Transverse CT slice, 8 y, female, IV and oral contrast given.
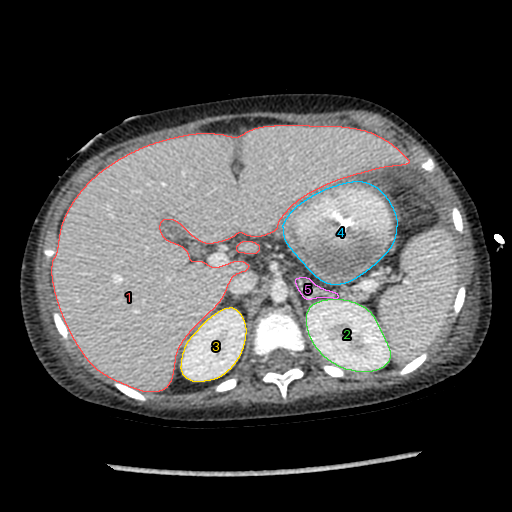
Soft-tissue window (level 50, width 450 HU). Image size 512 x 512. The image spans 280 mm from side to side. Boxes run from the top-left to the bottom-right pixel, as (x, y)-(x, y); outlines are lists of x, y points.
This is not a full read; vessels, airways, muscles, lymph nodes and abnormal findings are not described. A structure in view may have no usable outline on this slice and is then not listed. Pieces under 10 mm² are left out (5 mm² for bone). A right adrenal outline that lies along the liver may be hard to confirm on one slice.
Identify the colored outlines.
1: liver
2: left kidney
3: right kidney
4: stomach
5: left adrenal gland
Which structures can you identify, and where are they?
- Spinal canal: (266, 348)-(291, 372)
- Liver: outline (274, 125) (341, 126) (365, 130) (391, 143) (409, 162) (372, 169) (328, 183) (299, 199) (282, 216) (274, 231) (261, 236) (239, 232) (222, 241) (205, 243) (176, 221) (164, 219) (159, 226) (162, 235) (182, 246) (192, 261) (202, 261) (212, 267) (243, 261) (249, 266) (231, 278) (220, 301) (182, 341) (167, 387) (159, 391) (142, 391) (97, 370) (84, 356) (64, 321) (51, 275) (61, 225) (74, 199) (103, 169) (149, 144) (196, 133) (237, 137) (254, 128); (236, 241)-(259, 253); about 135.1 cm² on this slice
- Gallbladder: outline (166, 221) (170, 221) (176, 224) (190, 238) (203, 246) (206, 250) (205, 254) (201, 257) (197, 257) (192, 254) (184, 244) (168, 237) (162, 229); about 1.9 cm² on this slice
- Spleen: outline (436, 228) (446, 229) (455, 246) (458, 265) (455, 294) (435, 339) (419, 355) (401, 364) (394, 358) (380, 318) (379, 301) (387, 290) (405, 280) (401, 258) (409, 242); about 21.0 cm² on this slice
- Stomach: outline (352, 181) (369, 183) (386, 196) (396, 215) (396, 234) (388, 251) (369, 269) (348, 282) (330, 284) (316, 277) (292, 251) (284, 239) (282, 225) (289, 213) (307, 198) (326, 188); about 25.8 cm² on this slice
- Left adrenal gland: outline (299, 277) (309, 278) (321, 288) (337, 293) (338, 297) (317, 297) (311, 299) (304, 298) (298, 290) (295, 283) (295, 279); about 1.7 cm² on this slice
- Right kidney: outline (229, 307) (236, 309) (245, 323) (245, 340) (239, 357) (230, 369) (217, 378) (204, 381) (192, 381) (186, 378) (182, 374) (180, 366) (187, 341) (208, 318); about 10.3 cm² on this slice
- Left kidney: outline (327, 299) (349, 300) (371, 312) (390, 350) (389, 361) (383, 367) (372, 371) (345, 369) (328, 360) (315, 347) (308, 334) (306, 313) (312, 304); about 13.8 cm² on this slice
- Skeleton: (54, 314)-(67, 337); (116, 384)-(144, 400); (217, 379)-(235, 391); (255, 313)-(303, 354); outline (294, 368) (299, 369) (303, 374) (300, 378) (293, 379) (287, 384) (285, 397) (282, 396) (280, 388) (276, 383) (272, 381) (266, 382) (263, 380) (265, 375) (269, 372) (282, 375) (288, 370); (324, 366)-(342, 377); (401, 354)-(426, 374); (422, 159)-(433, 170); (452, 208)-(462, 231); (453, 288)-(464, 312)
- Outer skin contour: outline (295, 93) (351, 96) (386, 108) (425, 138) (460, 179) (473, 201) (487, 237) (491, 270) (489, 324) (473, 359) (450, 378) (398, 399) (353, 409) (270, 419) (156, 419) (96, 405) (64, 389) (44, 368) (28, 337) (22, 314) (20, 276) (34, 220) (79, 150) (98, 134) (141, 114) (232, 98)